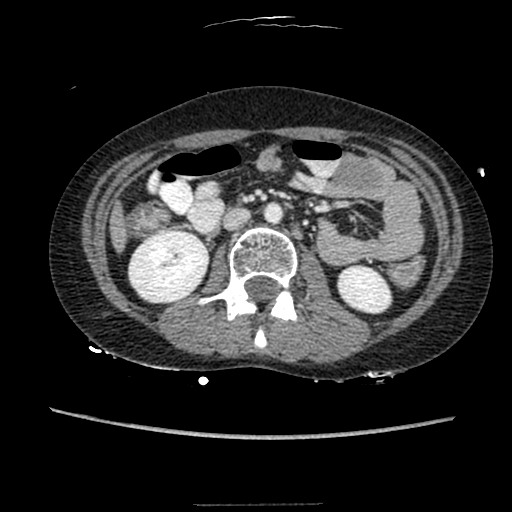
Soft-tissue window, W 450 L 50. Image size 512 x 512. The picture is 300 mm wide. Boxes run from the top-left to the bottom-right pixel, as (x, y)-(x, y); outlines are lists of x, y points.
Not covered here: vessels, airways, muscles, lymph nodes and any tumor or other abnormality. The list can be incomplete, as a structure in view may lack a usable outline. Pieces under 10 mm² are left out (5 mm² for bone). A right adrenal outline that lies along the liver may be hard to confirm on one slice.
Axial CT, female aged 12, with intravenous and oral contrast.
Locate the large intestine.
At (126, 200)-(170, 238); (384, 256)-(425, 289).
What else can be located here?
Liver: (109, 201)-(125, 253)
Right kidney: outline (169, 230) (186, 231) (195, 236) (207, 250) (208, 264) (203, 278) (190, 293) (174, 301) (153, 303) (141, 298) (134, 290) (128, 277) (128, 266) (139, 244) (158, 232)
Small intestine: outline (224, 143) (238, 147) (243, 165) (223, 173) (188, 180) (193, 192) (199, 184) (208, 180) (218, 181) (223, 189) (219, 195) (224, 203) (219, 233) (213, 238) (206, 238) (196, 231) (184, 213) (175, 214) (156, 194) (149, 192) (146, 185) (154, 169) (166, 158) (178, 152) (198, 151); (256, 142)-(282, 172); outline (296, 139) (331, 142) (359, 156) (369, 154) (392, 167) (397, 181) (412, 183) (419, 197) (419, 222) (424, 229) (421, 250) (398, 261) (365, 258) (343, 266) (325, 261) (317, 247) (317, 219) (327, 219) (343, 236) (370, 240) (384, 230) (384, 202) (359, 197) (325, 197) (288, 185) (296, 170) (313, 175) (291, 150)
Left kidney: (337, 265)-(391, 313)
Skeleton: outline (254, 228) (274, 230) (288, 239) (295, 252) (295, 272) (286, 285) (265, 274) (259, 273) (248, 278) (243, 286) (247, 299) (255, 309) (251, 313) (241, 313) (230, 319) (224, 299) (215, 298) (205, 303) (201, 300) (217, 296) (227, 288) (230, 283) (230, 253) (239, 238); (255, 331)-(265, 346); (272, 292)-(296, 319)
Outer skin contour: outline (244, 86) (289, 86) (313, 90) (386, 112) (424, 132) (467, 175) (489, 223) (493, 268) (481, 310) (471, 326) (448, 349) (420, 365) (376, 370) (348, 381) (318, 381) (252, 366) (203, 371) (183, 371) (176, 367) (155, 369) (91, 342) (68, 316) (52, 282) (48, 242) (56, 207) (76, 171) (103, 144) (127, 128) (198, 96)